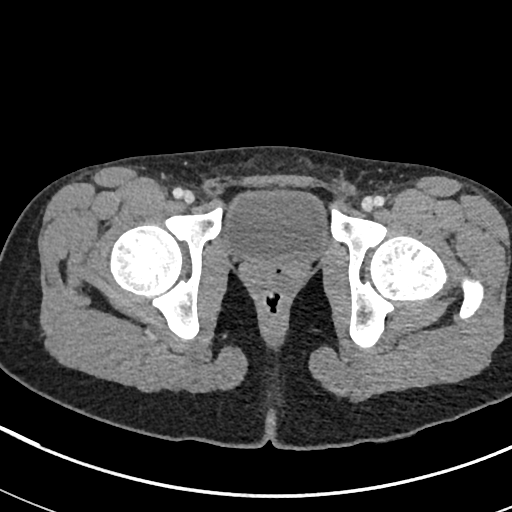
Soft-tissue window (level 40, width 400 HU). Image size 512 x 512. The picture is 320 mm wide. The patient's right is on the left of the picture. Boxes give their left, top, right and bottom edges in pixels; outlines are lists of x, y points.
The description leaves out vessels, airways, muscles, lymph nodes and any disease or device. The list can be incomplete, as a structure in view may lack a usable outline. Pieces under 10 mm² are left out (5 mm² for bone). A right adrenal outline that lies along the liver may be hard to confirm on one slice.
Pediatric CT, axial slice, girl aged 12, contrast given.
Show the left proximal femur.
Outline (396, 236) (413, 237) (427, 245) (440, 258) (446, 274) (446, 283) (432, 296) (422, 300) (394, 300) (381, 294) (373, 284) (370, 276) (372, 256) (383, 242); outline (466, 277) (474, 278) (481, 283) (483, 287) (483, 298) (480, 306) (471, 316) (467, 318) (460, 318) (459, 312) (464, 297) (462, 281).
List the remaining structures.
Right femoral head: outline (144, 225) (157, 226) (168, 232) (177, 242) (182, 254) (181, 270) (175, 283) (163, 293) (153, 296) (138, 295) (122, 288) (115, 281) (110, 270) (110, 255) (115, 241) (127, 230)
Urinary bladder: outline (254, 190) (314, 194) (325, 210) (327, 237) (324, 250) (315, 256) (284, 254) (255, 261) (232, 255) (226, 249) (223, 238) (228, 207) (237, 194)
Rectum: outline (264, 286) (280, 289) (285, 294) (283, 318) (281, 325) (279, 326) (267, 325) (262, 318) (257, 294) (260, 289)
Other bones: outline (219, 207) (222, 210) (220, 230) (214, 238) (206, 240) (201, 249) (201, 271) (196, 302) (198, 331) (192, 338) (184, 339) (171, 330) (163, 313) (152, 303) (159, 295) (167, 293) (181, 281) (186, 282) (192, 275) (188, 243) (178, 239) (166, 226) (165, 221) (176, 215) (206, 214); outline (333, 209) (349, 217) (378, 223) (386, 229) (383, 238) (365, 251) (359, 267) (360, 282) (362, 284) (367, 282) (377, 294) (382, 295) (393, 306) (383, 319) (382, 332) (369, 347) (357, 344) (349, 333) (350, 251) (345, 242) (338, 241) (332, 235)
Skin surface: outline (245, 146) (293, 146) (431, 166) (465, 176) (510, 202) (510, 401) (382, 443) (311, 452) (271, 446) (233, 449) (192, 441) (159, 441) (92, 421) (38, 397) (1, 371) (1, 244) (40, 191) (71, 172) (121, 158)